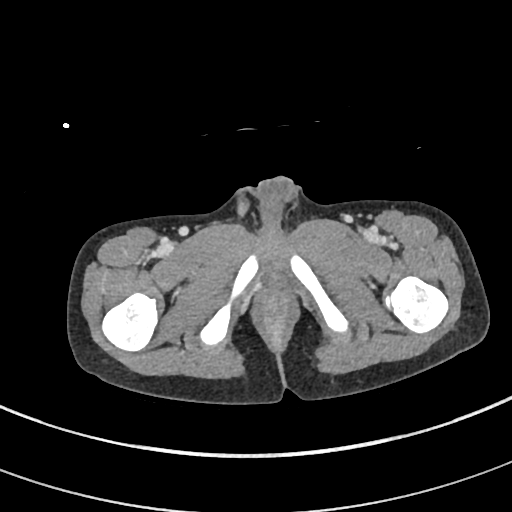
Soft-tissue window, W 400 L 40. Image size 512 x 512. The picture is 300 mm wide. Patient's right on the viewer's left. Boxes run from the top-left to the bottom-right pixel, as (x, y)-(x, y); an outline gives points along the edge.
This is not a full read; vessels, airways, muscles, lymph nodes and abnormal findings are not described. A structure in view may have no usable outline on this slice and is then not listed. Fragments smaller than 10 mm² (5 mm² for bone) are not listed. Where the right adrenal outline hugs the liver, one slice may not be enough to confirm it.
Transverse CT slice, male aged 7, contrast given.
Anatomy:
| Label | Position |
|---|---|
| Rectum | (262, 297)-(286, 346) |
| Gonad | (237, 195)-(249, 209) |
| Upper right femur | (102, 293)-(157, 350) |
| Upper left femur | (385, 276)-(447, 332) |
| Remaining bones | (201, 304)-(229, 344); outline (252, 255) (255, 257) (257, 262) (257, 269) (243, 289) (238, 294) (232, 297) (232, 291) (238, 272) (242, 264); outline (295, 255) (301, 258) (307, 264) (330, 301) (344, 317) (347, 322) (347, 327) (345, 330) (337, 331) (327, 324) (312, 293) (292, 270) (291, 260) |
| Body surface (skin) | outline (276, 177) (291, 180) (312, 199) (322, 203) (408, 200) (428, 204) (448, 215) (467, 241) (487, 297) (489, 324) (483, 338) (452, 359) (385, 387) (315, 401) (290, 395) (273, 403) (257, 405) (214, 405) (142, 395) (110, 385) (79, 365) (68, 340) (66, 307) (74, 262) (90, 237) (107, 226) (128, 220) (207, 212) (242, 188) |